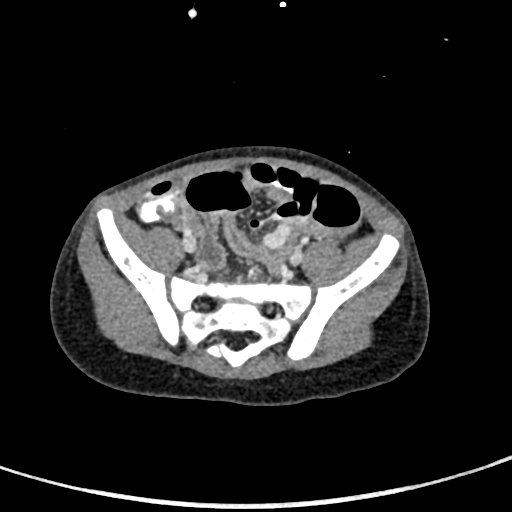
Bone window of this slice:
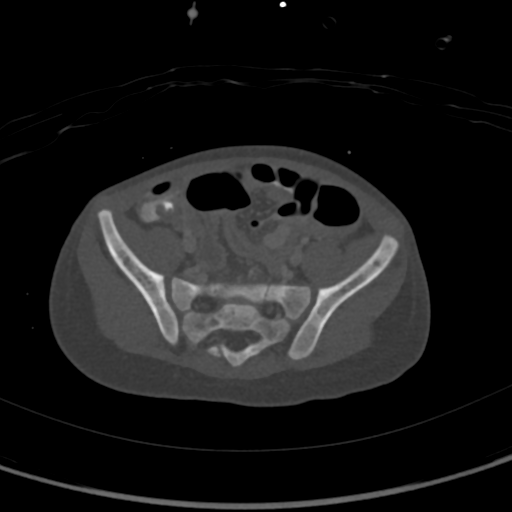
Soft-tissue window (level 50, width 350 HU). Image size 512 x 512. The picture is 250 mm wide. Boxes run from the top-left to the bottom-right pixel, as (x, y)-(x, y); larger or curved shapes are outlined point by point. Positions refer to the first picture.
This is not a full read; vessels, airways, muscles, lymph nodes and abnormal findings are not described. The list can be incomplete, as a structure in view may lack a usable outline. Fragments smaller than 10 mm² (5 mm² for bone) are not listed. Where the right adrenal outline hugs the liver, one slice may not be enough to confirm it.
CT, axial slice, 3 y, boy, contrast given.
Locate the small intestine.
Outline (181, 177) (184, 178) (182, 187) (183, 203) (187, 212) (197, 225) (199, 232) (198, 237) (196, 237) (187, 229) (177, 230) (170, 224) (162, 221) (160, 206) (165, 202) (174, 201) (179, 197); outline (250, 162) (281, 164) (319, 180) (309, 217) (292, 226) (282, 244) (277, 247) (270, 247) (262, 241) (263, 236) (277, 226) (274, 220) (267, 221) (257, 230) (250, 229) (247, 224) (250, 218) (265, 218) (274, 208) (274, 202) (264, 194) (263, 188) (251, 191) (232, 171) (233, 168).
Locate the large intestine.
At (137, 178)-(179, 223); outline (216, 169) (234, 174) (250, 193) (253, 204) (237, 212) (235, 218) (251, 238) (267, 248) (279, 248) (295, 226) (310, 218) (316, 193) (323, 181) (344, 186) (357, 196) (361, 204) (359, 225) (340, 237) (302, 235) (276, 277) (259, 260) (234, 253) (220, 225) (218, 233) (226, 265) (217, 272) (205, 271) (195, 261) (200, 228) (186, 207) (183, 190) (190, 176).
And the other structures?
Bones: outline (103, 209) (111, 212) (119, 234) (135, 255) (146, 266) (163, 276) (166, 298) (173, 309) (179, 329) (174, 343) (164, 337) (143, 296) (112, 258) (106, 246) (98, 218) (98, 213); outline (174, 278) (206, 286) (305, 286) (309, 289) (310, 299) (296, 318) (287, 320) (288, 329) (278, 341) (241, 364) (233, 365) (222, 355) (212, 354) (209, 349) (222, 345) (238, 352) (258, 342) (261, 335) (252, 329) (219, 328) (195, 343) (191, 341) (182, 328) (185, 313) (172, 299) (171, 284) with a hole (203, 292) (217, 295) (225, 301) (215, 313) (208, 316) (201, 316) (189, 309) (192, 299) with a hole (263, 300) (279, 302) (285, 309) (286, 317) (278, 320) (263, 318) (253, 305); outline (385, 235) (393, 237) (397, 242) (397, 249) (387, 266) (374, 279) (335, 309) (308, 355) (299, 359) (292, 358) (289, 355) (290, 347) (315, 302) (318, 290) (339, 282) (356, 270) (374, 252)
Skin surface: outline (232, 146) (279, 146) (316, 154) (370, 184) (401, 213) (413, 235) (425, 275) (429, 327) (421, 353) (400, 375) (375, 387) (338, 397) (290, 405) (241, 405) (121, 391) (89, 377) (62, 350) (50, 319) (50, 288) (62, 247) (86, 205) (107, 188) (129, 178) (185, 156)